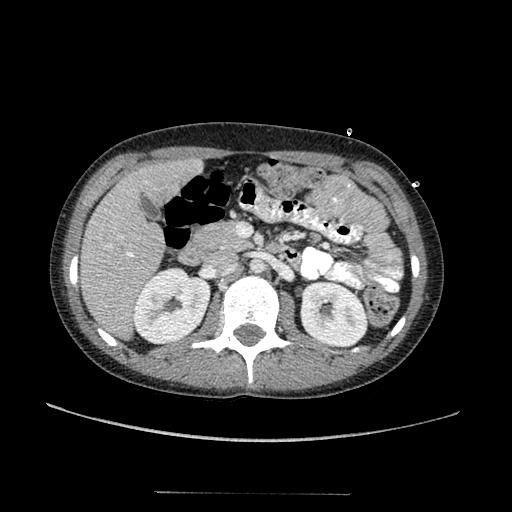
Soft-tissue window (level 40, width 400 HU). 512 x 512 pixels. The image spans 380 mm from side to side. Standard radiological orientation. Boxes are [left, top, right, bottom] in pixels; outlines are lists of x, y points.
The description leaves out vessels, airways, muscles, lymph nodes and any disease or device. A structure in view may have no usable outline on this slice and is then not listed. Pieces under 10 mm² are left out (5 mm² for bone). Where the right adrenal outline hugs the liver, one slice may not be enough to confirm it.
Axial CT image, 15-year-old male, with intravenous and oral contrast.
Anatomy:
Liver: outline 190,158 202,160 202,169 167,201 160,203 146,192 137,191 139,211 145,219 160,227 165,248 157,266 134,297 131,337 121,339 96,321 82,296 81,247 86,225 104,196 128,174 150,164
Right kidney: outline 171,267 183,270 190,278 204,280 209,286 209,298 203,316 194,329 169,343 157,343 143,337 136,329 134,307 146,283 158,272
Gallbladder: [138, 192, 161, 221]
Large intestine: outline 216,169 224,173 226,183 233,190 233,196 225,216 223,219 198,226 191,237 173,255 170,255 166,251 167,235 162,226 164,205 198,175 205,173 208,176; [255, 158, 325, 198]; [363, 280, 400, 328]
Duodenum: [178, 241, 210, 265]; outline 269,243 282,243 296,250 301,255 300,270 297,272 281,254 271,252 265,249 264,247
Pancreas: [192, 220, 255, 251]
Spinal canal: [233, 324, 265, 346]
Small intestine: outline 330,174 349,178 366,193 378,198 387,209 392,220 389,234 404,257 404,277 397,291 387,289 378,278 369,279 359,289 325,278 305,277 301,270 306,246 316,247 340,260 362,261 366,258 365,244 362,241 340,244 317,231 291,223 265,222 241,208 237,202 248,177 258,180 269,196 289,201 318,189
Left kidney: outline 318,282 336,283 345,287 361,304 366,317 366,329 362,337 354,344 349,346 329,345 319,341 305,329 301,320 303,292 310,284
Skeleton: [69, 257, 77, 283]; [98, 329, 116, 345]; outline 245,277 261,278 274,290 278,302 274,331 280,339 289,342 281,347 275,346 260,351 255,356 250,382 246,361 236,350 226,346 217,352 211,347 192,346 196,342 214,340 222,332 225,293 234,283 with a hole 246,322 257,324 266,333 253,346 242,345 233,334 236,327; [391, 318, 404, 335]; [412, 256, 419, 276]
Outer skin contour: outline 206,122 269,124 346,134 385,154 415,185 437,230 443,259 443,283 429,326 396,367 362,387 315,399 206,399 171,395 119,379 98,366 77,345 60,318 50,284 52,241 68,195 87,168 116,144 154,130